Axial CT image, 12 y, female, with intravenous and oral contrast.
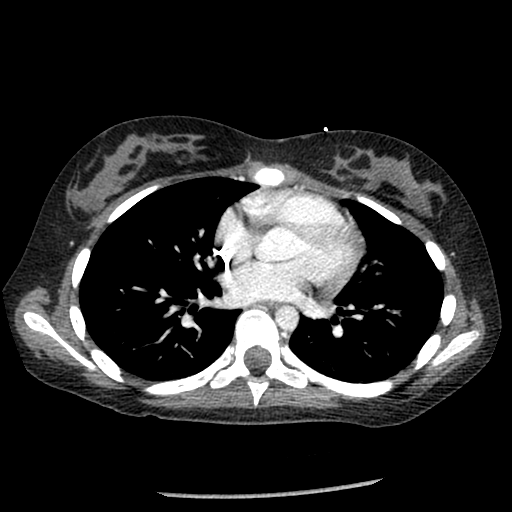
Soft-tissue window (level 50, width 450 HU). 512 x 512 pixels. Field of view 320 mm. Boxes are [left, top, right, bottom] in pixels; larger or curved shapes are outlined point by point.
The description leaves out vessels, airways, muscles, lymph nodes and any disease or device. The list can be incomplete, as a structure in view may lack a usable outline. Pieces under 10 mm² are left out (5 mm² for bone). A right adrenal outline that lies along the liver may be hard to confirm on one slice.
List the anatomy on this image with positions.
Right breast: outline 138,129 161,133 203,132 209,137 215,156 204,163 188,166 177,166 157,156 148,156 132,183 111,204 88,217 72,216 66,207 64,195 73,176 123,135; about 23.9 cm² on this slice
Right lung: outline 199,178 227,178 254,187 223,210 213,230 210,252 203,256 196,251 190,257 200,272 204,272 203,263 207,267 211,272 210,279 220,292 210,297 197,287 192,297 176,301 163,287 155,287 153,302 166,302 167,310 159,319 164,320 176,313 182,328 193,329 197,333 196,342 203,330 195,320 196,315 191,310 193,306 197,308 196,313 203,308 234,311 233,331 224,349 203,368 184,375 150,379 122,367 94,340 80,304 80,285 94,247 114,222 147,196 with a hole 200,227 206,230 200,240 196,229 with a hole 132,285 139,285 150,291 131,290 129,288 with a hole 174,324 176,326 160,344 152,342 with a hole 176,341 194,357 179,347 175,349 172,346; about 81.5 cm² on this slice
Heart: outline 261,188 295,189 317,194 334,204 361,236 364,243 361,256 334,296 287,301 247,299 221,282 217,272 215,238 222,216 230,206; about 53.0 cm² on this slice
Spinal canal: outline 253,346 261,346 267,349 270,352 272,358 270,365 259,374 250,371 244,364 243,360 244,353
Esophagus: [258, 301, 278, 309]
Left lung: outline 348,202 370,208 413,235 423,245 441,279 441,304 431,332 405,365 382,378 360,378 331,363 327,370 316,368 290,346 297,329 309,320 328,322 331,335 338,340 344,335 345,321 360,322 369,312 382,310 402,317 400,308 387,307 384,301 369,307 357,307 352,301 340,299 359,288 369,268 384,265 377,257 368,259 366,237; about 50.3 cm² on this slice
Left breast: outline 347,143 360,144 384,153 410,153 414,174 421,182 440,180 445,185 447,197 442,214 435,219 423,218 389,197 329,176 323,168 327,155; about 19.7 cm² on this slice
Skeleton: outline 26,312 33,312 40,315 47,321 54,331 68,345 81,356 91,362 95,367 93,369 90,369 76,359 57,340 45,333 33,330 24,319 24,314; outline 72,306 75,306 80,311 83,318 83,339 80,339 74,331 69,316 69,310; outline 85,248 89,250 89,257 83,270 83,273 75,287 72,284 71,278 73,265 78,254; outline 95,349 104,353 118,367 119,375 122,379 121,381 115,380 110,377 97,365 91,355 92,350; outline 152,186 156,186 156,188 142,197 116,218 111,221 108,221 108,218 112,212 120,204 138,192; outline 251,309 265,312 275,324 279,346 287,346 301,362 319,374 352,384 388,381 391,386 385,392 370,397 349,396 309,379 304,387 294,387 266,374 271,354 255,344 243,356 249,373 235,377 226,385 216,388 210,385 220,371 218,369 203,385 192,390 173,394 155,394 147,390 155,384 193,376 210,366 228,347 234,349 238,320 244,312; outline 249,381 258,381 259,383 267,382 268,384 261,394 257,404 254,404 254,397 248,384; outline 262,168 278,169 283,174 284,178 276,185 264,186 254,178 256,172; outline 358,197 367,198 390,211 399,219 400,223 396,223 388,219 372,207 361,202 358,199; outline 434,335 438,335 440,337 440,343 438,348 422,366 416,369 416,364 420,350 425,343; outline 429,241 434,243 444,256 445,266 443,269 438,268 430,256 426,248 426,243; outline 472,331 476,331 478,335 468,345 444,361 436,365 432,363 434,359 448,346 454,338 461,334; outline 448,295 452,295 455,298 456,305 451,320 447,324 444,324 441,318 441,308 444,298
Outer skin contour: outline 161,115 203,118 264,138 325,130 365,130 402,140 427,155 451,178 466,199 491,263 500,324 495,344 484,365 466,383 426,412 403,423 382,427 339,421 227,425 132,416 52,387 34,376 18,349 2,291 24,252 44,200 69,160 98,134 127,120